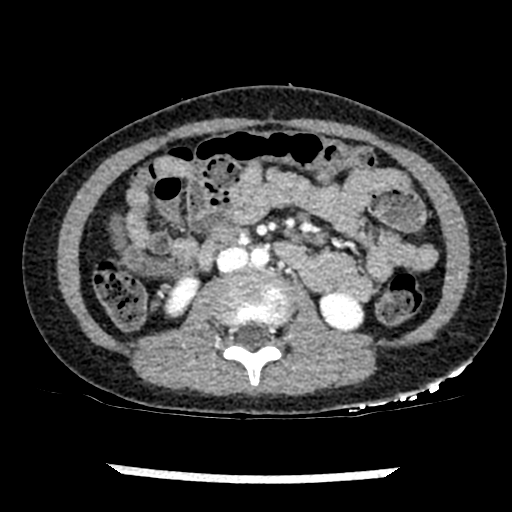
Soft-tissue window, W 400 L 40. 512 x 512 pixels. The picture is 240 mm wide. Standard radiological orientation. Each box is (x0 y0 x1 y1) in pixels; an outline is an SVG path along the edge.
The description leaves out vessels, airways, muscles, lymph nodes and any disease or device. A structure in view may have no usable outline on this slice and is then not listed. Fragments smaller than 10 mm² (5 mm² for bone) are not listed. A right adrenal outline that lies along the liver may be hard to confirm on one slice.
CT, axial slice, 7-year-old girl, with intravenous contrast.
Outlined structures:
| Structure | Location |
|---|---|
| Spinal canal | (240 329 262 349) |
| Small intestine | outline M160 156L177 158L189 165L221 156L240 165L260 161L266 167L276 165L283 172H298L311 183L318 171L332 174L340 183L358 168L404 170L426 205V219L420 228L403 237L419 247L430 242L439 259L425 272L396 267L388 278L374 287L373 295L365 302L340 291L312 292L298 273L276 256L272 247L275 240H289L312 250L329 246L341 249L355 259L363 274L366 272V254L358 244L340 235L325 221L289 206L271 208L258 222L239 227L215 253L209 273L187 274L165 281L144 279L120 263L108 241L107 224L111 210L122 214L127 211L129 207L124 195L128 188L144 192L155 181L158 173L154 161Z |
| Large intestine | outline M105 259L114 260L123 271L135 276L146 290V319L143 325L134 331L123 332L106 313L96 296L92 285V271L97 263Z; (129 159 156 190); outline M238 129L315 132L325 138L339 139L353 147L370 146L377 162L370 168L354 166L335 172L321 169L311 172L265 159L240 163L223 154L189 163L164 152L168 148L182 145L193 149L205 138Z; (375 271 424 326) |
| Right kidney | outline M187 276L192 277L198 281L197 289L186 309L181 314L175 317H171L164 310L166 300L176 284L182 278Z |
| Left kidney | (320 293 364 331) |
| Bones | outline M231 346H239L251 353H255L266 346H273L279 350L280 356L277 359L267 361L261 367L259 371V381L256 385H253L250 383L247 369L245 366L238 360L227 359L224 356V351Z; outline M272 288L279 289V292L283 296L282 299L284 303H281L282 301L279 298L270 302L271 304H275L273 311L279 314L281 317H277L269 322L257 318L246 319L244 322H234L238 308L245 307L243 303L246 302L250 305L253 304L255 306L261 303L266 305L267 304L264 299V294Z |
| Skin surface | outline M250 85L312 88L349 98L392 116L446 152L484 195L507 246L510 280L501 311L487 340L471 362L454 377L415 398L354 412L215 415L148 407L114 396L74 373L48 346L26 301L22 252L32 214L49 186L80 155L118 129L181 100Z |